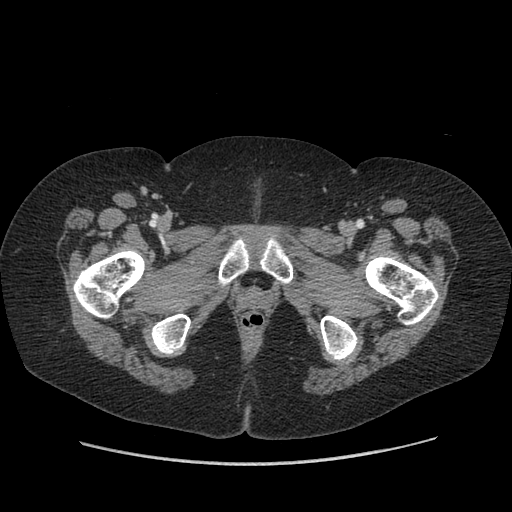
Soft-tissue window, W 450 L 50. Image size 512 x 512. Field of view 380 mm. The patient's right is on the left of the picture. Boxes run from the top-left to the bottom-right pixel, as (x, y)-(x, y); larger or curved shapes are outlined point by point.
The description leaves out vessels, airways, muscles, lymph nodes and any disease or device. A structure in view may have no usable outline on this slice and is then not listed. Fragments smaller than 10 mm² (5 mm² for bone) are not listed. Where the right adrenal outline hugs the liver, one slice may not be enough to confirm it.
Axial CT image, female, 13 years old, with intravenous and oral contrast.
Structures:
The right proximal femur is at outline (124, 251) (134, 252) (142, 258) (143, 271) (139, 278) (120, 295) (115, 313) (108, 318) (97, 317) (79, 302) (73, 285) (81, 271); 16.4 cm². The rectum is at (233, 286)-(274, 342); 9.9 cm². Left proximal femur at outline (378, 257) (389, 258) (416, 270) (432, 282) (438, 296) (428, 312) (416, 323) (407, 325) (401, 322) (397, 314) (402, 307) (392, 298) (379, 292) (369, 284) (366, 278) (366, 268) (369, 262); 15.9 cm². Other bones: (152, 314)-(190, 353); outline (240, 239) (243, 242) (244, 248) (247, 253) (247, 268) (238, 273) (229, 281) (222, 283) (218, 277) (220, 265) (233, 245); outline (271, 239) (277, 244) (291, 265) (292, 278) (287, 282) (278, 279) (270, 272) (264, 269) (260, 263) (264, 257) (264, 253) (267, 248) (268, 242); (320, 315)-(356, 359). Skin surface: outline (232, 136) (300, 140) (319, 146) (350, 164) (379, 157) (411, 160) (444, 170) (467, 184) (491, 210) (511, 244) (509, 297) (486, 362) (473, 373) (420, 395) (378, 418) (345, 431) (302, 439) (261, 439) (249, 435) (213, 438) (143, 425) (103, 411) (34, 375) (26, 366) (12, 332) (1, 292) (0, 271) (1, 239) (28, 194) (54, 169) (90, 152) (139, 147) (173, 158) (205, 142).